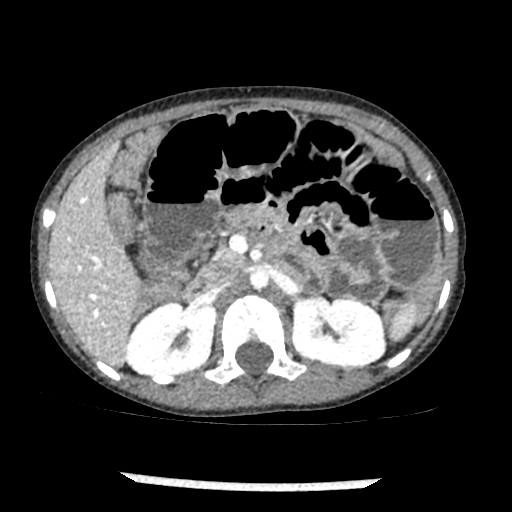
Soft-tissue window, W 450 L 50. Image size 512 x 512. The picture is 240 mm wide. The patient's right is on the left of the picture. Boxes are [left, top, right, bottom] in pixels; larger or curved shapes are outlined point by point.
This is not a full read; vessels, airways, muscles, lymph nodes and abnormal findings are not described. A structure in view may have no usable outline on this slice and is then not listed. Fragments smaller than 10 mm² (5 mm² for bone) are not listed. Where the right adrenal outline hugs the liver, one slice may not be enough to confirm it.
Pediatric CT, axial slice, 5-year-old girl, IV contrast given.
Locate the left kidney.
Outline 337,299 360,302 378,314 385,346 383,353 374,361 362,365 340,365 305,357 296,350 292,337 294,304 301,300 310,300 322,309.
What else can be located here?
Liver: outline 118,140 119,146 104,181 105,213 111,232 138,276 139,286 124,346 124,361 115,366 97,357 68,321 54,288 49,248 56,213 70,184 95,156
Large bowel: [107, 191, 135, 244]; outline 166,123 168,123 169,126 149,155 139,175 137,186 135,188 115,186 111,182 108,174 114,159 124,148 125,141 137,132; outline 175,267 185,267 190,273 190,278 181,292 181,298 179,300 160,303 148,309 132,321 142,280 153,272 159,272; outline 334,118 346,120 392,146 403,155 405,164 401,167 389,159 381,156 367,144 357,131 343,123 336,121; outline 440,252 443,256 441,277 439,286 433,298 431,311 425,321 420,326 417,325 417,304 412,300 408,300 404,301 398,306 393,313 387,328 385,329 383,323 384,300 398,298 407,291 419,285 431,272
Right kidney: outline 169,303 181,305 185,313 208,305 215,309 209,355 200,365 188,371 157,375 138,373 126,360 130,336 144,317
Small bowel: outline 258,106 285,109 301,121 324,119 346,126 375,154 394,165 425,193 437,216 440,243 433,263 418,284 401,291 389,287 380,299 373,302 328,293 309,293 266,262 265,248 260,241 225,221 220,221 212,232 205,235 184,262 157,270 145,270 141,266 139,252 144,237 142,203 147,171 166,132 174,123 199,114
Duodenum: outline 204,265 213,266 216,269 217,274 214,282 201,295 190,301 185,301 183,298 184,290 199,269
Pancreas: [212, 247, 246, 267]
Vertebral canal: [235, 341, 273, 372]
Spleen: [388, 302, 416, 341]
Bone: [43, 209, 55, 227]; [45, 281, 56, 307]; [97, 361, 120, 380]; [152, 374, 173, 384]; outline 247,295 254,295 265,301 277,312 282,323 286,354 293,362 306,368 295,378 289,379 267,371 273,361 274,353 271,347 256,335 240,344 235,351 236,363 243,373 223,384 204,375 219,366 219,361 224,355 221,330 227,309 237,299; [387, 349, 410, 367]; [438, 280, 449, 308]; [443, 209, 453, 232]
Body surface (skin): outline 234,86 316,87 366,100 396,118 427,147 444,170 457,197 465,227 464,283 459,305 447,331 432,352 411,371 350,403 316,411 241,417 193,417 159,411 108,389 81,370 60,347 38,308 30,274 32,219 46,182 64,157 92,132 132,108 191,90